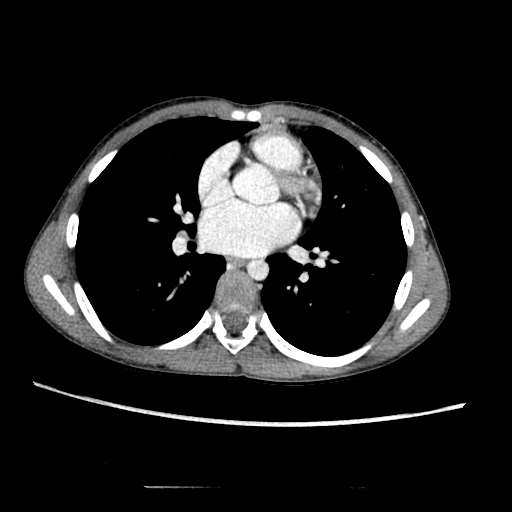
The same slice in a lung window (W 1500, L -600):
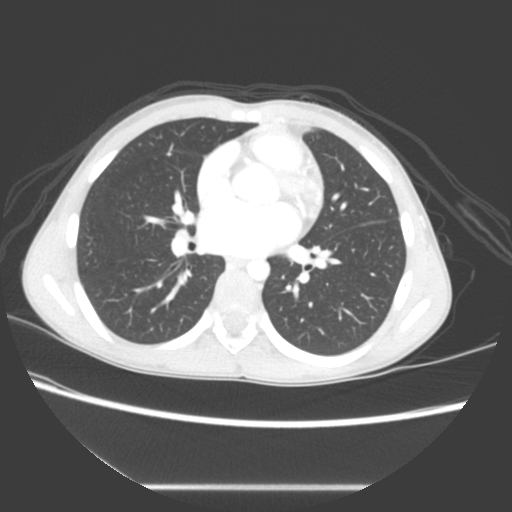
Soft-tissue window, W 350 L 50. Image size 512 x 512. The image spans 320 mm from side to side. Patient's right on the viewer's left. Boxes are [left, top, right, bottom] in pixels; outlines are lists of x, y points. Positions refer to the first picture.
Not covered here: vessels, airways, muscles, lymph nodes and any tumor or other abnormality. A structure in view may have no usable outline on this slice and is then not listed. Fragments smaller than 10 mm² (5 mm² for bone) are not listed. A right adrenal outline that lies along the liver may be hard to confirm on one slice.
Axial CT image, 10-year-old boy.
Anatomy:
| Organ or tissue | Where |
|---|---|
| Right lung | outline 200,116 254,125 238,137 218,145 203,158 197,174 199,210 196,214 184,209 178,191 173,195 173,213 184,226 194,225 194,231 191,234 185,227 178,229 171,240 171,251 178,258 191,254 220,256 225,261 225,268 215,282 209,304 190,329 168,341 135,343 117,335 102,322 80,282 76,265 80,211 93,182 131,140 158,124 with a hole 147,215 162,219 164,224 147,222 with a hole 186,269 191,275 175,295 164,302 177,277 |
| Heart | outline 265,128 283,130 309,151 320,181 319,210 300,236 269,254 249,257 206,250 196,236 196,220 201,213 197,186 202,166 219,148 |
| Spinal canal | [223, 310, 247, 332] |
| Esophagus | [229, 256, 248, 267] |
| Thymus | [253, 122, 291, 132] |
| Left lung | outline 312,128 327,130 350,144 387,183 397,206 405,243 403,274 383,322 367,340 338,355 311,353 287,341 272,324 262,302 262,289 270,273 267,261 270,256 282,254 291,262 300,264 301,272 295,279 302,284 310,278 304,268 306,265 324,268 328,262 340,262 330,256 332,253 328,249 321,249 318,245 308,249 299,243 318,217 324,199 322,174 303,140 303,134 with a hole 294,283 299,288 296,297 285,288 |
| Bones | outline 46,275 48,275 54,281 61,294 71,306 73,313 68,313 48,290 44,283 44,276; [66, 214, 77, 246]; outline 76,284 78,284 82,289 109,339 106,339 100,335 93,328 84,315 77,302 74,287; outline 111,152 115,153 109,162 98,175 90,181 88,178 92,168 102,158; outline 206,311 211,318 211,322 192,341 183,346 172,349 161,348 161,346 189,332 201,320; outline 217,314 226,331 224,336 228,339 243,339 244,336 242,332 248,325 249,319 252,316 255,318 254,326 256,333 243,347 235,353 232,353 219,340 213,330 215,325 215,316; [232, 111, 244, 118]; [247, 111, 260, 120]; outline 264,313 267,316 274,330 286,342 303,352 315,356 338,357 357,351 368,345 369,347 360,356 341,366 315,366 302,362 280,351 271,341 265,330 260,325; outline 361,146 372,152 385,165 391,176 391,181 388,181 376,170 362,152 360,148; outline 409,271 412,274 412,282 410,289 402,306 400,308 397,308 395,304 396,292 402,278; [401, 213, 414, 245]; outline 425,299 429,302 426,309 407,328 402,329 402,322 410,312 421,301 |
| Skin surface | outline 186,96 210,96 242,104 278,100 313,104 344,116 382,144 402,168 415,191 447,273 449,304 435,330 409,352 379,369 327,383 277,385 242,378 205,379 129,369 76,347 48,323 31,303 24,286 26,258 44,222 84,160 112,129 148,106 |